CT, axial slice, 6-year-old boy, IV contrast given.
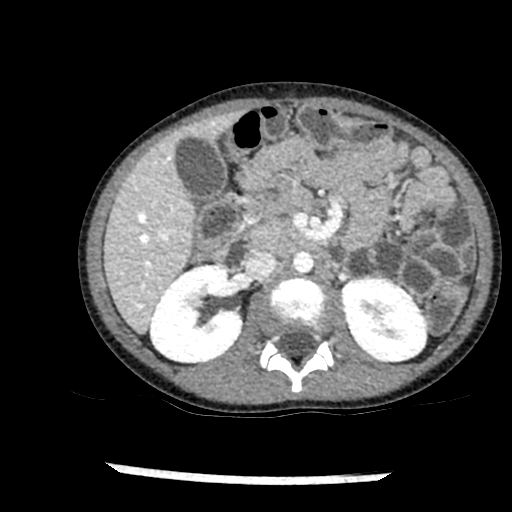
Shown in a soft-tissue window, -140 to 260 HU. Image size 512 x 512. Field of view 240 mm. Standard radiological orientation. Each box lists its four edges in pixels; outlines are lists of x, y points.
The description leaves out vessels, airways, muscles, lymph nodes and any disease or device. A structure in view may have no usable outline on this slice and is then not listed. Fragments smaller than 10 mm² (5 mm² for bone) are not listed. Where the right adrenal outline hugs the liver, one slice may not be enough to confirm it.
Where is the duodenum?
Outline (242, 235) (246, 235) (248, 237) (250, 250) (246, 256) (242, 268) (238, 271) (231, 273) (223, 263) (215, 263) (212, 260) (211, 254) (213, 251) (228, 241); outline (332, 237) (337, 238) (346, 249) (343, 259) (338, 263) (324, 259) (307, 249) (307, 247) (311, 244) (321, 242).
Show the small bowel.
Outline (294, 135) (318, 150) (328, 150) (335, 145) (363, 149) (400, 136) (429, 150) (436, 163) (447, 169) (448, 184) (472, 215) (473, 236) (457, 250) (462, 265) (460, 276) (436, 283) (419, 304) (393, 279) (378, 275) (348, 276) (339, 266) (348, 255) (348, 248) (340, 237) (346, 220) (346, 207) (343, 200) (329, 189) (321, 188) (316, 192) (328, 206) (323, 216) (300, 211) (291, 214) (279, 212) (253, 222) (256, 207) (242, 193) (236, 181) (236, 171) (251, 154) (265, 145).
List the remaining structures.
- Liver: outline (234, 110) (239, 110) (240, 115) (214, 139) (187, 133) (173, 145) (173, 171) (193, 210) (192, 245) (185, 265) (158, 298) (145, 332) (138, 334) (119, 313) (104, 270) (106, 225) (116, 194) (139, 158) (161, 137) (193, 120)
- Gallbladder: outline (185, 135) (200, 136) (212, 141) (221, 154) (227, 177) (222, 191) (212, 199) (202, 200) (191, 196) (178, 180) (174, 165) (174, 147) (176, 142)
- Pancreas: outline (279, 214) (287, 215) (307, 242) (303, 249) (295, 251) (286, 258) (279, 257) (263, 247) (253, 247) (248, 234) (249, 229) (254, 224)
- Large bowel: outline (228, 191) (237, 193) (248, 200) (254, 207) (253, 214) (241, 234) (231, 237) (211, 251) (211, 258) (208, 262) (190, 263) (194, 244) (194, 221) (200, 208) (205, 203) (215, 200); outline (268, 102) (326, 106) (350, 117) (384, 122) (391, 126) (393, 135) (365, 147) (354, 148) (337, 142) (330, 147) (319, 148) (295, 133) (266, 143) (240, 161) (233, 162) (223, 149) (226, 131) (245, 112); outline (473, 240) (476, 245) (476, 263) (467, 281) (470, 288) (469, 292) (456, 320) (448, 332) (440, 337) (434, 336) (429, 331) (424, 314) (423, 307) (426, 297) (438, 284) (457, 280) (462, 276) (463, 264) (460, 257) (460, 250)
- Right kidney: outline (202, 265) (223, 265) (228, 275) (217, 292) (206, 294) (197, 302) (195, 309) (199, 315) (196, 326) (202, 328) (222, 310) (237, 312) (242, 318) (242, 326) (230, 347) (218, 357) (201, 362) (180, 362) (164, 356) (155, 348) (149, 336) (149, 327) (156, 306) (168, 286) (184, 272)
- Left kidney: outline (372, 277) (387, 279) (401, 287) (424, 317) (427, 328) (425, 344) (408, 359) (379, 361) (366, 353) (350, 332) (342, 306) (342, 288) (351, 280)
- Bone: outline (269, 343) (273, 345) (276, 351) (287, 360) (292, 368) (297, 372) (304, 367) (315, 354) (319, 346) (323, 343) (325, 343) (329, 348) (332, 363) (325, 369) (317, 369) (305, 375) (301, 380) (300, 389) (298, 391) (295, 391) (292, 388) (291, 380) (286, 374) (279, 370) (269, 369) (261, 364) (260, 358) (262, 351); outline (297, 278) (307, 280) (316, 285) (323, 296) (321, 310) (313, 321) (306, 321) (299, 317) (287, 316) (272, 302) (272, 293) (279, 285) (287, 280)
- Body surface (skin): outline (278, 81) (344, 86) (406, 110) (441, 133) (464, 155) (491, 200) (501, 243) (501, 275) (492, 314) (468, 353) (437, 381) (409, 397) (374, 407) (324, 411) (225, 413) (203, 409) (172, 398) (137, 376) (107, 346) (90, 318) (80, 286) (78, 243) (89, 201) (110, 164) (148, 128) (200, 98) (243, 84)